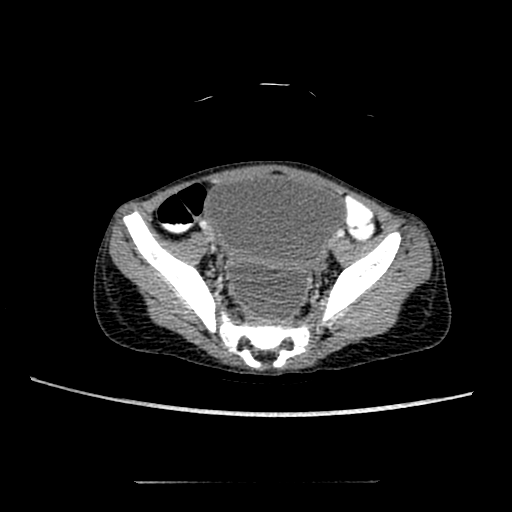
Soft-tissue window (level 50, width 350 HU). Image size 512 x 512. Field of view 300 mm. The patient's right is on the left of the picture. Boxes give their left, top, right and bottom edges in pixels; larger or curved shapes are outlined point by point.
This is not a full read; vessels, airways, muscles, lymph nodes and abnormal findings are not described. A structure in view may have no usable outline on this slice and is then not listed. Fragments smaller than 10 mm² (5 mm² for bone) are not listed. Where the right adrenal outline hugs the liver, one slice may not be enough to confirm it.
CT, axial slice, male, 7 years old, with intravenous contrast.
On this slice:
| Structure | Location |
|---|---|
| Large intestine | left=155, top=181, right=208, bottom=233; about 6.5 cm² on this slice |
| Urinary bladder | outline (268, 174) (288, 176) (326, 188) (343, 198) (344, 219) (327, 237) (315, 262) (299, 264) (227, 254) (206, 221) (204, 206) (215, 185); about 34.0 cm² on this slice |
| Rectum | outline (227, 258) (286, 264) (311, 270) (311, 286) (298, 313) (290, 320) (279, 323) (246, 316) (236, 304) (227, 284) (225, 274); about 15.0 cm² on this slice |
| Small intestine | left=345, top=195, right=374, bottom=240; about 3.4 cm² on this slice |
| Skeleton | outline (134, 212) (139, 214) (153, 238) (163, 249) (194, 268) (199, 274) (215, 305) (214, 331) (211, 331) (201, 318) (187, 306) (185, 300) (177, 294) (177, 290) (141, 254) (123, 220) (125, 216); outline (223, 313) (228, 318) (228, 321) (235, 326) (273, 326) (282, 329) (305, 327) (309, 334) (307, 343) (303, 347) (305, 350) (288, 357) (285, 362) (278, 367) (274, 365) (274, 362) (278, 358) (280, 351) (291, 351) (295, 346) (294, 341) (290, 336) (286, 336) (272, 348) (263, 349) (254, 345) (245, 335) (241, 335) (237, 340) (235, 350) (231, 351) (220, 333) (220, 327) (224, 322) (222, 319); left=238, top=350, right=259, bottom=367; outline (394, 232) (399, 234) (400, 241) (397, 251) (387, 269) (352, 302) (330, 318) (324, 320) (330, 292) (340, 274) (353, 263) (366, 256) (389, 234) |
| Outer skin contour | outline (254, 160) (285, 160) (314, 166) (420, 219) (439, 250) (449, 295) (450, 323) (441, 341) (423, 351) (346, 369) (298, 375) (246, 376) (135, 351) (110, 339) (96, 318) (93, 278) (100, 243) (116, 210) (129, 200) (208, 168) |